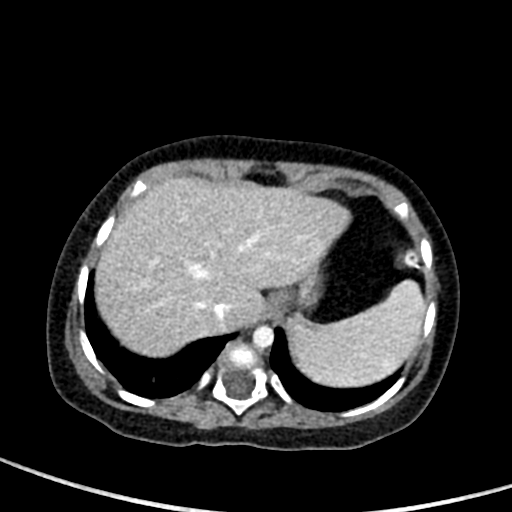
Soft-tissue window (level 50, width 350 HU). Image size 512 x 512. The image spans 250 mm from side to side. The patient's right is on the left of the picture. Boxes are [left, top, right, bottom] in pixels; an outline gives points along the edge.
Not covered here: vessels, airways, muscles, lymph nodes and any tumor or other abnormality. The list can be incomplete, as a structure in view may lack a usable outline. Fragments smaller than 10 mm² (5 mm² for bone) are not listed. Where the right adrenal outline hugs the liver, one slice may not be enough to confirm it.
Pediatric CT, axial slice, boy aged 3, contrast given.
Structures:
| Label | Position |
|---|---|
| Spinal canal | [223, 370, 255, 399] |
| Right lung | outline 88,295 91,312 100,330 118,350 140,358 169,360 183,356 207,338 227,336 228,339 215,358 185,389 165,397 141,395 124,386 94,350 86,330 |
| Left lung | outline 277,330 280,330 283,335 290,364 300,375 317,386 335,390 349,390 366,388 390,379 391,383 373,399 347,409 328,411 308,407 288,392 270,363 270,354 |
| Esophagus | [264, 297, 283, 320] |
| Liver | outline 182,176 294,190 340,205 349,212 351,220 309,275 290,285 266,286 258,291 263,298 262,322 236,331 197,337 173,353 156,357 129,348 110,330 96,302 96,269 101,250 124,210 150,189 |
| Spleen | outline 408,280 415,282 421,291 423,320 417,341 392,372 371,383 356,386 325,385 306,374 292,347 292,319 311,328 337,324 385,302 398,284 |
| Stomach | [282, 270, 324, 311] |
| Small intestine | [394, 248, 419, 270] |
| Skeleton | [78, 267, 87, 301]; outline 82,333 85,335 93,351 95,360 101,370 99,370 85,354 82,346; [97, 217, 113, 244]; [120, 391, 153, 406]; [133, 181, 145, 195]; [201, 374, 209, 386]; outline 256,369 260,370 265,375 264,387 266,394 263,397 260,397 249,404 240,413 237,413 230,405 223,400 218,399 214,395 213,390 219,379 225,390 225,395 228,398 234,400 247,400 251,398 252,392 256,386 256,375 254,373; [232, 349, 252, 363]; [272, 375, 289, 401]; outline 400,379 403,379 403,381 399,388 383,403 372,409 355,415 344,415 351,411 372,404; [395, 203, 407, 216]; [421, 240, 431, 267]; [424, 304, 434, 334] |
| Outer skin contour | outline 214,134 311,141 358,150 399,168 417,184 432,205 455,257 460,291 459,317 443,377 424,410 403,429 350,450 279,452 243,446 171,447 123,437 73,408 56,390 47,360 46,313 54,270 74,224 105,183 133,158 164,144 |